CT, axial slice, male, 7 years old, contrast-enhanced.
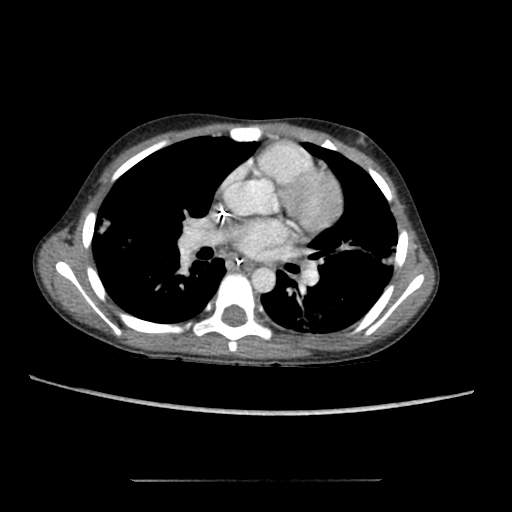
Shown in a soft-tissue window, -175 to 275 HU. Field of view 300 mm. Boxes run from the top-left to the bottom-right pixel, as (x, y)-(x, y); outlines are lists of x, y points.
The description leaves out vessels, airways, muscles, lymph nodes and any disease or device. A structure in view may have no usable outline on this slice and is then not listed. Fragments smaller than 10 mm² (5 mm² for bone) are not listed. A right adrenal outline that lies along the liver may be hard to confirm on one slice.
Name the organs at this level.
Right lung, heart, spinal canal, esophagus and left lung.
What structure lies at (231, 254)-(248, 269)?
Esophagus.
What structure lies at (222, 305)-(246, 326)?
Spinal canal.
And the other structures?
- Right lung: outline (200, 136) (224, 136) (235, 142) (257, 144) (253, 153) (224, 177) (203, 216) (193, 217) (186, 209) (183, 210) (181, 232) (175, 243) (179, 266) (174, 273) (187, 278) (203, 248) (210, 248) (212, 257) (223, 261) (225, 272) (213, 295) (192, 317) (171, 323) (143, 319) (117, 304) (102, 282) (92, 251) (92, 240) (95, 235) (103, 234) (111, 222) (102, 217) (97, 224) (98, 211) (116, 181) (132, 167) (163, 148)
- Heart: outline (279, 140) (294, 142) (327, 167) (339, 187) (342, 210) (331, 224) (315, 234) (294, 255) (272, 263) (261, 263) (230, 244) (214, 243) (208, 235) (207, 219) (222, 182) (255, 153)
- Left lung: outline (307, 143) (337, 152) (364, 170) (385, 198) (397, 230) (397, 242) (381, 259) (392, 270) (377, 299) (353, 323) (336, 331) (321, 333) (307, 321) (299, 327) (277, 323) (266, 312) (261, 300) (263, 294) (275, 287) (276, 274) (282, 271) (295, 284) (285, 289) (287, 294) (294, 295) (302, 304) (308, 289) (320, 280) (319, 267) (326, 259) (325, 255) (315, 255) (319, 250) (310, 244) (333, 226) (344, 212) (341, 182) (323, 159) (305, 147) with a hole (342, 242) (353, 247) (350, 250) (336, 252) (336, 248); (286, 264)-(297, 272)
- Bones: outline (58, 262) (64, 262) (68, 265) (85, 294) (102, 314) (120, 331) (119, 334) (117, 334) (113, 328) (91, 306) (72, 281) (62, 275) (56, 269) (56, 264); (82, 213)-(95, 247); (87, 268)-(104, 299); outline (160, 142) (165, 143) (140, 159) (113, 179) (115, 172) (130, 158); outline (121, 315) (130, 316) (139, 320) (155, 324) (178, 327) (180, 328) (180, 331) (159, 333) (138, 331) (126, 324); outline (229, 275) (242, 276) (251, 287) (254, 304) (253, 320) (270, 333) (268, 338) (255, 334) (244, 335) (234, 341) (236, 343) (234, 350) (231, 350) (228, 345) (231, 340) (217, 331) (207, 331) (201, 335) (196, 334) (194, 331) (195, 325) (209, 319) (214, 314) (220, 287) (224, 279) with a hole (232, 303) (239, 305) (246, 312) (248, 320) (241, 326) (231, 327) (223, 323) (220, 319) (223, 309); (231, 127)-(260, 140); (322, 140)-(336, 149); outline (390, 286) (392, 286) (393, 289) (389, 299) (382, 310) (371, 323) (357, 331) (356, 329) (366, 315); outline (421, 274) (423, 276) (423, 280) (419, 287) (406, 296) (380, 325) (371, 333) (367, 334) (367, 330) (385, 315) (388, 310) (399, 299) (413, 279); (369, 169)-(392, 199); (395, 231)-(408, 265)
- Skin surface: outline (185, 113) (246, 119) (314, 118) (353, 128) (368, 137) (400, 173) (437, 261) (437, 289) (421, 317) (396, 342) (379, 353) (311, 367) (224, 365) (147, 358) (94, 339) (65, 321) (46, 300) (36, 281) (33, 260) (37, 245) (60, 219) (97, 161) (119, 138) (151, 120)